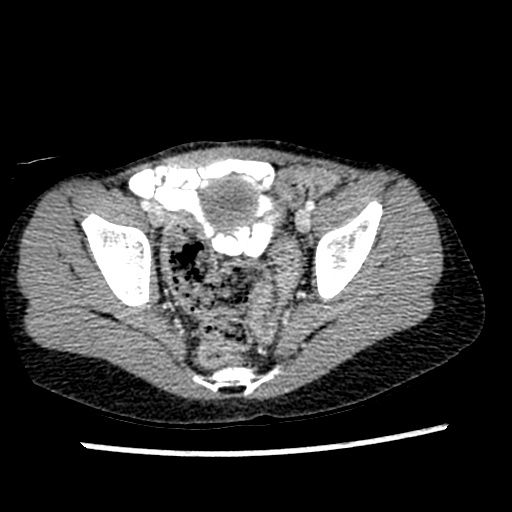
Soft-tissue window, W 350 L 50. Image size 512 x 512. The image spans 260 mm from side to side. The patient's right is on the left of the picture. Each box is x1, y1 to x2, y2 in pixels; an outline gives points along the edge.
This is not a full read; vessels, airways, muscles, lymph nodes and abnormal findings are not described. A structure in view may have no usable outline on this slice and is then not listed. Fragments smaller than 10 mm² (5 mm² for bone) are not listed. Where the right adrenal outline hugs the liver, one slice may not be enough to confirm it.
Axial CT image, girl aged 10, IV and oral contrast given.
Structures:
Small bowel: outline [229, 158, 271, 164, 274, 167, 271, 186, 259, 192, 242, 178, 226, 176, 210, 179, 201, 190, 200, 210, 211, 226, 230, 229, 243, 224, 253, 215, 261, 194, 268, 196, 275, 218, 267, 245, 259, 256, 218, 252, 188, 209, 169, 210, 155, 199, 136, 195, 129, 188, 128, 181, 134, 173, 152, 166, 164, 164, 191, 168]
Large bowel: outline [295, 164, 320, 166, 335, 172, 341, 179, 331, 189, 307, 198, 297, 208, 291, 209, 281, 224, 281, 229, 297, 240, 305, 263, 301, 278, 279, 316, 272, 340, 267, 345, 258, 344, 245, 320, 238, 316, 217, 316, 195, 323, 178, 306, 162, 274, 160, 248, 166, 223, 174, 214, 182, 214, 200, 228, 215, 254, 262, 260, 276, 228, 274, 181, 280, 170]
Bladder: x1=201 y1=179 x2=255 y2=226
Rectum: outline [218, 318, 241, 319, 250, 334, 250, 346, 245, 353, 243, 363, 238, 367, 209, 370, 200, 367, 194, 362, 193, 354, 199, 341, 200, 324]
Bone: outline [91, 214, 113, 224, 136, 228, 147, 239, 150, 250, 150, 273, 149, 293, 144, 303, 128, 305, 114, 293, 106, 281, 82, 226, 83, 221]; outline [236, 368, 245, 368, 249, 370, 253, 375, 250, 379, 252, 383, 260, 380, 273, 370, 276, 369, 277, 372, 269, 379, 260, 383, 249, 393, 245, 392, 246, 386, 239, 383, 237, 379, 227, 380, 226, 385, 222, 385, 215, 390, 194, 380, 194, 377, 197, 377, 210, 384, 215, 384, 217, 381, 212, 377, 215, 374, 223, 370]; outline [373, 201, 381, 206, 382, 212, 365, 259, 341, 290, 330, 298, 322, 297, 318, 291, 315, 263, 316, 250, 320, 240, 327, 233, 349, 223]
Body surface (skin): outline [241, 139, 281, 140, 338, 156, 384, 164, 399, 170, 424, 188, 449, 217, 481, 287, 484, 319, 473, 342, 441, 366, 377, 397, 337, 411, 301, 418, 263, 418, 212, 425, 157, 424, 99, 411, 40, 386, 24, 363, 1, 299, 1, 240, 21, 212, 50, 186, 75, 174, 112, 168, 187, 142]